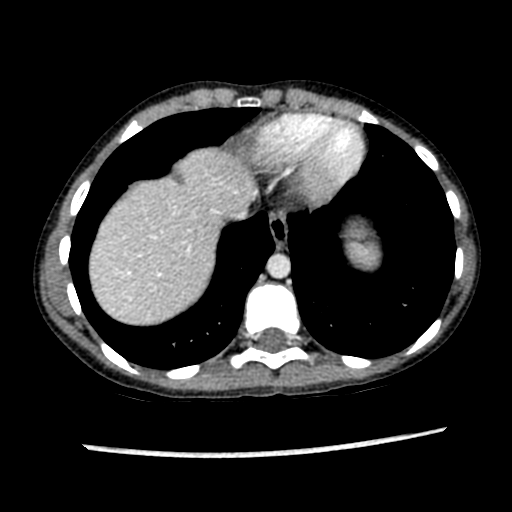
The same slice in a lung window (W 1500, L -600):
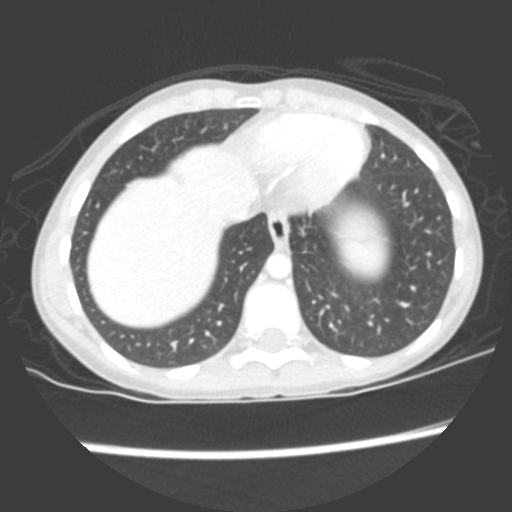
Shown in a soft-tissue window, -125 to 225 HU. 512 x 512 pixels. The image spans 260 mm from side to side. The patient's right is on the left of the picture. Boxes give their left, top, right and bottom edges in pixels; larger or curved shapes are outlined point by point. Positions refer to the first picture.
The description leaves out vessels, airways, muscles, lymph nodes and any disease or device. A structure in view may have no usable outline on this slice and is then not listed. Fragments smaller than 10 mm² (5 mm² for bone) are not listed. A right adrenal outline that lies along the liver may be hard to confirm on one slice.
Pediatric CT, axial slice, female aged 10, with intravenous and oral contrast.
Anatomy:
| Label | Position |
|---|---|
| Spinal canal | left=259, top=328, right=285, bottom=352 |
| Right lung | outline (212, 108) (255, 108) (257, 112) (220, 143) (193, 147) (172, 161) (160, 175) (139, 177) (125, 186) (99, 220) (89, 246) (89, 290) (101, 311) (115, 322) (133, 328) (154, 328) (186, 313) (202, 299) (214, 278) (222, 234) (232, 224) (248, 220) (260, 212) (265, 213) (273, 250) (245, 294) (235, 333) (221, 349) (188, 365) (167, 368) (142, 365) (127, 359) (109, 345) (82, 308) (70, 268) (74, 226) (98, 172) (122, 144) (164, 118) |
| Left lung | outline (369, 124) (380, 126) (403, 141) (433, 173) (451, 213) (455, 244) (453, 276) (437, 316) (408, 345) (379, 357) (340, 353) (328, 348) (309, 331) (300, 314) (294, 290) (288, 244) (289, 216) (305, 212) (311, 214) (332, 206) (341, 190) (358, 176) (370, 150) (366, 130) with a hole (347, 206) (361, 207) (373, 214) (387, 239) (387, 260) (375, 277) (353, 273) (339, 256) (331, 226) (336, 212) |
| Heart | outline (288, 110) (346, 118) (359, 124) (365, 135) (366, 154) (360, 168) (323, 205) (308, 207) (295, 203) (286, 191) (281, 171) (261, 171) (248, 161) (246, 143) (251, 133) (279, 112) |
| Esophagus | left=269, top=212, right=287, bottom=245 |
| Liver | outline (206, 146) (218, 146) (241, 156) (256, 179) (255, 192) (245, 214) (228, 219) (219, 233) (214, 268) (206, 289) (186, 310) (156, 325) (135, 326) (113, 318) (96, 300) (89, 278) (90, 252) (102, 220) (135, 183) (160, 178) (181, 157) |
| Spleen | left=342, top=240, right=383, bottom=273 |
| Bones | left=59, top=237, right=69, bottom=263; left=67, top=284, right=80, bottom=313; left=70, top=182, right=89, bottom=213; outline (104, 344) (121, 356) (135, 372) (133, 373) (128, 371) (108, 359) (102, 350) (102, 346); left=122, top=121, right=141, bottom=140; left=168, top=366, right=197, bottom=379; outline (294, 347) (303, 351) (306, 357) (290, 359) (278, 367) (270, 367) (262, 361) (254, 359) (247, 360) (240, 366) (235, 367) (231, 361) (234, 356) (243, 353) (249, 348) (254, 348) (257, 350) (274, 354); left=240, top=98, right=258, bottom=106; left=246, top=284, right=299, bottom=333; left=344, top=356, right=368, bottom=368; left=359, top=111, right=376, bottom=123; outline (436, 321) (439, 322) (439, 328) (434, 336) (422, 346) (409, 353) (409, 350) (418, 339); left=416, top=146, right=437, bottom=169; left=446, top=192, right=459, bottom=216; left=455, top=249, right=463, bottom=277 |
| Skin surface | outline (281, 80) (315, 80) (362, 94) (412, 125) (448, 162) (469, 200) (480, 245) (479, 277) (461, 321) (438, 348) (414, 365) (383, 379) (312, 397) (178, 401) (123, 387) (98, 374) (52, 332) (40, 313) (34, 294) (36, 247) (48, 214) (65, 183) (90, 148) (119, 118) (157, 92) (195, 81) (262, 84) |